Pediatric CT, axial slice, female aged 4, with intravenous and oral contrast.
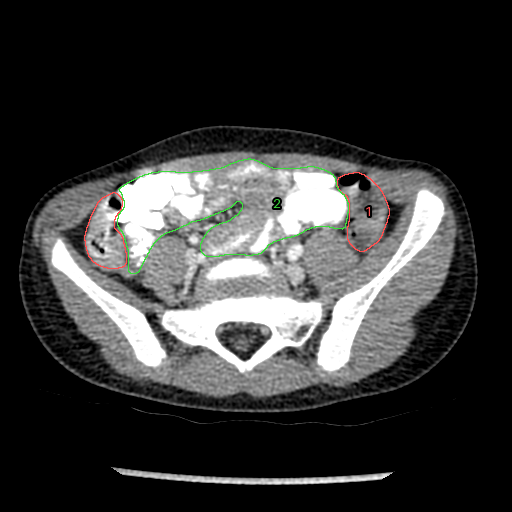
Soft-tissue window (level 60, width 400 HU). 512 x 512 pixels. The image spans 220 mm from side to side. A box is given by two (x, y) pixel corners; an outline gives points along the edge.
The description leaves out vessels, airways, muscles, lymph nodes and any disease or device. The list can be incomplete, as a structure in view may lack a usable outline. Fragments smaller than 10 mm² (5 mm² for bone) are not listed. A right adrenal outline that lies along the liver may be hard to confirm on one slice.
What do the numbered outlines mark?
1: large intestine
2: small intestine
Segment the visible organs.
Large intestine: (84, 192)-(126, 268); outline (353, 172) (359, 172) (370, 178) (382, 191) (389, 208) (389, 215) (381, 237) (364, 251) (355, 249) (347, 239) (349, 202) (347, 197) (338, 189) (336, 181) (338, 177)
Small intestine: outline (248, 158) (273, 168) (314, 166) (333, 174) (348, 203) (345, 227) (312, 227) (274, 241) (258, 254) (204, 255) (200, 250) (202, 238) (211, 227) (239, 212) (242, 204) (237, 201) (223, 211) (165, 233) (153, 244) (139, 271) (128, 271) (128, 250) (117, 225) (118, 214) (124, 206) (118, 189) (121, 186) (151, 172) (208, 170)
Bones: outline (59, 239) (77, 266) (96, 285) (143, 315) (165, 353) (159, 364) (150, 366) (139, 360) (132, 345) (118, 325) (85, 291) (53, 265) (51, 261) (52, 250); outline (262, 296) (268, 299) (286, 297) (303, 303) (319, 302) (321, 316) (299, 346) (285, 345) (243, 372) (207, 346) (181, 340) (162, 324) (162, 317) (167, 311) (192, 311) (210, 304) (211, 300) with a hole (229, 320) (265, 324) (271, 329) (272, 337) (249, 360) (243, 362) (225, 349) (215, 336) (217, 326); (207, 258)-(262, 279); outline (421, 190) (427, 190) (443, 203) (443, 213) (435, 231) (425, 245) (378, 291) (355, 333) (347, 361) (332, 371) (324, 369) (317, 362) (318, 352) (323, 335) (332, 321) (336, 303) (346, 294) (371, 281) (391, 260) (408, 231) (417, 195)
Skin surface: outline (216, 125) (312, 132) (381, 154) (429, 164) (449, 178) (465, 204) (471, 223) (477, 285) (466, 326) (438, 364) (417, 380) (386, 393) (309, 411) (241, 414) (173, 407) (108, 391) (77, 377) (50, 355) (30, 325) (19, 285) (22, 241) (35, 205) (50, 189) (73, 176) (169, 136)